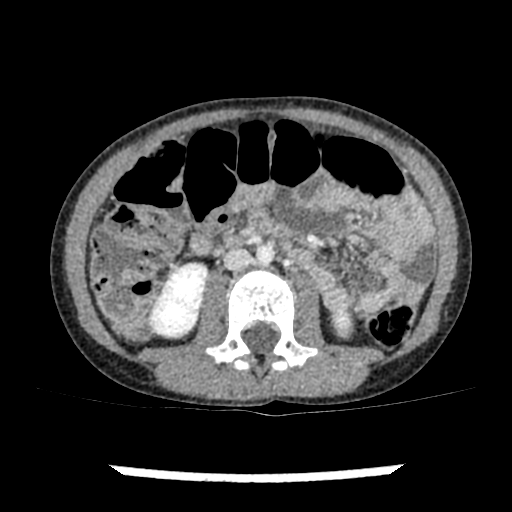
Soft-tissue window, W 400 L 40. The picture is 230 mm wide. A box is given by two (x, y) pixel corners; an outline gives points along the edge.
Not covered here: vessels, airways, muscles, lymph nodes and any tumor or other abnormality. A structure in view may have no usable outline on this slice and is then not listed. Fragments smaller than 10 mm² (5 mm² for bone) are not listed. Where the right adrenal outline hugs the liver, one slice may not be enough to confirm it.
Transverse CT slice, 5-year-old female, IV contrast given.
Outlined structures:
- Spinal canal: outline (256, 325) (266, 325) (275, 332) (276, 337) (273, 346) (263, 353) (257, 353) (252, 351) (247, 346) (244, 340) (243, 334) (245, 330)
- Duodenum: (226, 236)-(244, 248)
- Small intestine: outline (253, 118) (267, 121) (291, 119) (329, 134) (343, 133) (364, 138) (382, 146) (395, 158) (410, 185) (428, 205) (437, 236) (434, 276) (416, 304) (400, 301) (383, 305) (361, 320) (346, 309) (331, 311) (313, 278) (282, 251) (273, 237) (261, 236) (248, 224) (245, 209) (223, 233) (222, 243) (215, 245) (210, 255) (195, 259) (184, 256) (194, 218) (182, 188) (188, 140) (201, 128) (235, 129) (239, 123) with a hole (363, 206) (378, 212) (382, 219) (368, 228) (351, 224) (354, 213) with a hole (354, 229) (363, 231) (376, 241) (376, 250) (361, 262) (387, 281) (388, 287) (382, 292) (351, 294) (338, 284) (332, 274) (316, 265) (312, 250) (289, 246) (292, 237) (305, 231) (348, 234); 60.4 cm²
- Large intestine: outline (168, 138) (177, 138) (185, 143) (180, 189) (192, 219) (184, 247) (167, 266) (149, 308) (147, 323) (151, 337) (141, 342) (130, 342) (110, 327) (94, 296) (90, 281) (90, 235) (96, 223) (116, 204) (112, 193) (114, 183) (136, 158); outline (401, 303) (406, 303) (413, 307) (415, 311) (415, 321) (406, 338) (393, 349) (387, 349) (381, 346) (366, 331) (365, 326) (367, 320) (374, 312) (381, 308); 30.2 cm²
- Right kidney: outline (191, 262) (201, 262) (206, 265) (208, 270) (199, 312) (193, 327) (181, 338) (169, 338) (153, 332) (149, 325) (149, 315) (167, 278) (175, 270); 6.3 cm²
- Left kidney: outline (337, 311) (345, 311) (349, 313) (354, 322) (353, 335) (350, 339) (346, 341) (337, 337) (332, 331) (331, 321) (332, 317); 1.2 cm²
- Bones: outline (260, 270) (285, 281) (293, 296) (293, 337) (301, 346) (317, 350) (316, 354) (309, 356) (301, 365) (288, 365) (282, 370) (272, 366) (275, 362) (284, 362) (286, 359) (274, 352) (281, 337) (280, 329) (275, 322) (265, 319) (253, 320) (240, 330) (240, 337) (249, 350) (248, 353) (229, 362) (218, 362) (206, 351) (219, 346) (226, 338) (229, 327) (229, 294) (236, 282) (246, 274); (234, 360)-(248, 369)
- Skin surface: outline (288, 96) (334, 100) (377, 115) (423, 143) (449, 173) (467, 218) (471, 270) (463, 305) (447, 336) (430, 359) (405, 382) (380, 395) (350, 403) (276, 403) (244, 409) (219, 409) (145, 395) (112, 380) (76, 346) (62, 321) (52, 290) (52, 237) (71, 188) (104, 149) (159, 116) (219, 99)